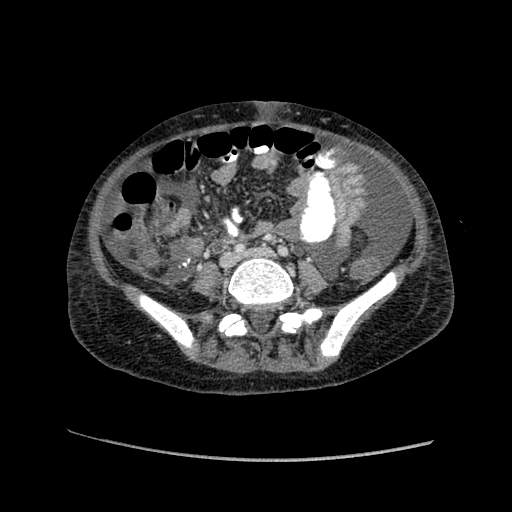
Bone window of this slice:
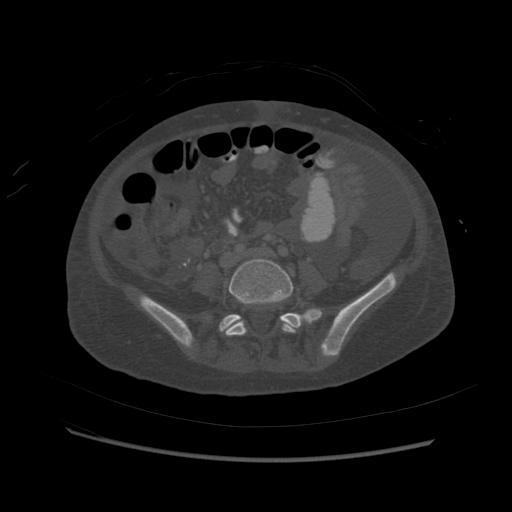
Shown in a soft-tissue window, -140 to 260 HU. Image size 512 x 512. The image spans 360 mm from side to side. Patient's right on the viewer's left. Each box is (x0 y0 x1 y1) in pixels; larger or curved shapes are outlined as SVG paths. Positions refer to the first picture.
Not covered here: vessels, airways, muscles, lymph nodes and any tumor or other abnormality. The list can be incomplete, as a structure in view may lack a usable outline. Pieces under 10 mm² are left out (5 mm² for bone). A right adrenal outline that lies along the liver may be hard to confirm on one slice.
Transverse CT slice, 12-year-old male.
Structures:
| Organ or tissue | Where |
|---|---|
| Large intestine | outline M118 207L131 208L137 211L141 216L145 228L159 256V262L152 268H147L144 266L136 255L131 244L115 234L111 214L113 210Z; (348 257 382 280) |
| Small intestine | outline M249 124L283 125L313 132L334 143L343 155L360 167L365 181L366 206L360 221L351 230L348 245L314 264L296 242L276 233H265L232 243L221 253L205 250L188 265L170 261L168 246L177 237L199 235L207 248L219 238L224 232V216L232 206L241 210L243 219L239 228L249 234L259 219L278 223L291 217L288 210L297 197L288 192L287 186L299 173L294 169L296 160L288 154L271 172L265 173L251 167L254 155L243 150L238 155L234 176L224 185L212 181L211 172L221 162L210 159H203L193 171L164 180L158 186L157 194L183 206L191 214L187 226L168 238L159 235L155 214L150 207L130 205L119 194V185L126 174L164 144L178 138Z |
| Bones | outline M142 296H146L158 303L175 314L185 323L192 337L189 346H186L178 341L143 308L140 304V298Z; (219 314 246 336); (228 258 293 304); outline M313 308L318 309L321 312V315L317 319L313 320L310 323L303 319L301 321V324L294 329V332H288L282 329L284 322L279 318L281 315L288 312L303 315L307 310Z; outline M390 272L394 274L396 282L395 286L371 304L357 318L346 334L336 355H324L322 353L321 344L326 338L338 312L349 303L363 295Z |
| Skin surface | outline M244 100L291 102L341 114L381 137L415 169L437 209L453 280L450 318L434 337L391 363L345 383L253 395L200 393L135 377L103 364L80 344L68 316L66 263L78 215L95 181L128 145L160 122L201 106Z |